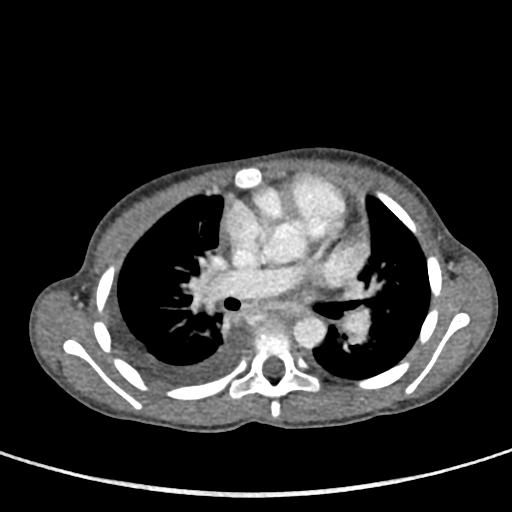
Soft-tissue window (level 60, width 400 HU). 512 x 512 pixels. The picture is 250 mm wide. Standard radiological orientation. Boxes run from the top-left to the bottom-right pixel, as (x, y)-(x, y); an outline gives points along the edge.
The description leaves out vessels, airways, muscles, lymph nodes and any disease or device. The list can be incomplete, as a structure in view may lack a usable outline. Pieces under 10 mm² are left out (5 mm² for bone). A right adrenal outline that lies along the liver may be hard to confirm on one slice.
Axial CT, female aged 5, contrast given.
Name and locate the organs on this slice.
- Spinal canal: (263, 357)-(283, 376)
- Right lung: outline (199, 196) (221, 199) (217, 244) (191, 255) (196, 262) (194, 269) (180, 264) (172, 267) (187, 276) (186, 281) (177, 283) (177, 287) (189, 297) (189, 302) (174, 307) (161, 305) (159, 308) (186, 313) (166, 329) (170, 334) (198, 315) (217, 316) (219, 318) (213, 325) (221, 341) (212, 353) (198, 361) (168, 363) (152, 353) (128, 326) (120, 307) (118, 282) (128, 255) (139, 241) (168, 213) with a hole (207, 326) (212, 329) (211, 340) (197, 335) (188, 336) (192, 329) (202, 331)
- Left lung: outline (370, 199) (378, 200) (415, 239) (425, 260) (429, 301) (419, 332) (400, 359) (374, 375) (346, 377) (328, 370) (316, 358) (316, 352) (335, 333) (333, 349) (336, 352) (340, 350) (350, 355) (351, 347) (366, 346) (372, 353) (371, 345) (377, 341) (372, 336) (376, 309) (369, 302) (389, 282) (397, 286) (400, 284) (389, 275) (381, 276) (388, 264) (384, 259) (376, 267) (370, 262); (361, 268)-(370, 280)
- Heart: outline (295, 173) (332, 180) (357, 198) (365, 219) (368, 253) (357, 272) (341, 287) (301, 286) (281, 295) (259, 297) (242, 284) (232, 263) (227, 214) (244, 194)
- Thymus: (217, 206)-(229, 252)
- Esophagus: (278, 310)-(292, 320)
- Skeleton: outline (70, 339) (76, 341) (104, 374) (119, 388) (138, 402) (141, 405) (141, 407) (138, 409) (134, 407) (124, 397) (112, 388) (86, 360) (78, 355) (68, 353) (63, 348) (63, 345) (67, 340); (94, 322)-(110, 351); outline (111, 267) (114, 270) (112, 282) (103, 307) (101, 310) (99, 310) (96, 301) (97, 288) (102, 276); outline (116, 359) (119, 359) (132, 367) (137, 372) (146, 388) (140, 389) (129, 382) (116, 367) (114, 363); outline (243, 360) (245, 362) (245, 367) (231, 378) (219, 391) (213, 394) (196, 399) (179, 399) (168, 395) (168, 392) (178, 388) (202, 385) (224, 378) (229, 375); outline (261, 334) (272, 334) (275, 336) (281, 334) (287, 341) (287, 350) (292, 358) (294, 367) (303, 374) (315, 378) (318, 388) (315, 390) (293, 389) (278, 396) (265, 395) (256, 391) (246, 393) (240, 397) (232, 397) (230, 395) (232, 383) (243, 378) (252, 368) (252, 362) (259, 352) (257, 340) (260, 339) with a hole (270, 353) (277, 354) (284, 361) (286, 367) (285, 375) (276, 386) (272, 386) (261, 372) (262, 362); (236, 168)-(260, 187); (271, 402)-(279, 416); outline (403, 363) (408, 364) (406, 370) (393, 382) (379, 388) (364, 388) (360, 385) (361, 382) (377, 376); outline (379, 193) (384, 194) (393, 200) (408, 215) (415, 226) (415, 231) (405, 224) (382, 201) (378, 195); outline (459, 313) (465, 313) (469, 317) (469, 321) (464, 326) (458, 328) (446, 340) (430, 369) (415, 388) (411, 392) (407, 393) (407, 387) (425, 369) (445, 335) (451, 321); (420, 310)-(437, 342); (428, 257)-(441, 295)
- Outer skin contour: outline (302, 147) (347, 149) (372, 156) (396, 168) (424, 193) (448, 229) (488, 270) (497, 295) (495, 325) (481, 352) (447, 390) (409, 411) (349, 425) (312, 429) (247, 425) (224, 432) (197, 433) (109, 417) (79, 402) (46, 373) (30, 340) (32, 308) (47, 287) (79, 266) (97, 225) (120, 199) (142, 184) (182, 168)